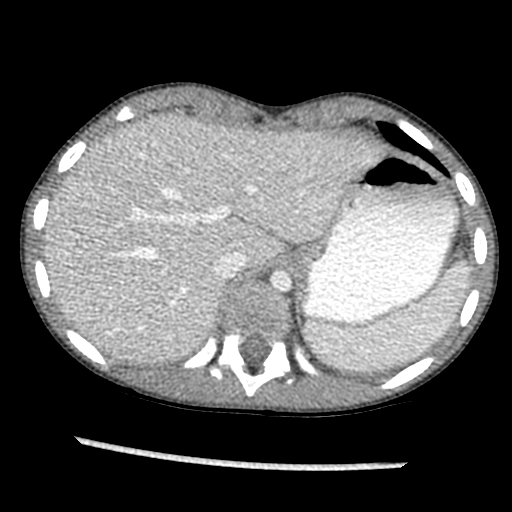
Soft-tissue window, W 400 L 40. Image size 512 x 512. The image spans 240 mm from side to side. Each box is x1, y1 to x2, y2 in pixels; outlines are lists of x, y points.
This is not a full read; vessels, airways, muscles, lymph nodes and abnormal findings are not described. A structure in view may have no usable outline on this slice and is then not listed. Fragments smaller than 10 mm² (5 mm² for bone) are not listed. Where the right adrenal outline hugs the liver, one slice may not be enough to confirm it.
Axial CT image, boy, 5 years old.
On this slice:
- Liver: outline [166, 111, 183, 112, 202, 122, 235, 130, 349, 130, 370, 136, 386, 146, 382, 154, 368, 162, 350, 180, 329, 226, 312, 247, 240, 270, 227, 283, 209, 335, 196, 350, 174, 363, 144, 365, 101, 350, 63, 315, 50, 282, 46, 233, 54, 200, 86, 153, 124, 124]
- Spinal canal: x1=239 y1=335 x2=270 y2=365
- Spleen: outline [462, 260, 467, 262, 468, 277, 453, 320, 438, 339, 407, 362, 378, 373, 351, 372, 323, 360, 307, 342, 304, 326, 310, 321, 363, 329, 401, 312, 426, 296, 451, 264]
- Stomach: outline [387, 152, 403, 154, 426, 164, 442, 177, 453, 194, 458, 221, 439, 272, 419, 295, 370, 323, 349, 324, 312, 317, 304, 306, 305, 267, 324, 244, 353, 180]
- Left lung: outline [384, 122, 396, 126, 423, 147, 438, 161, 443, 169, 439, 169, 420, 156, 394, 145, 385, 137, 380, 129, 379, 125]
- Bones: x1=33 y1=199 x2=48 y2=229; x1=35 y1=261 x2=50 y2=296; x1=58 y1=142 x2=85 y2=171; outline [69, 330, 75, 332, 89, 342, 98, 351, 105, 362, 102, 364, 94, 361, 80, 351, 70, 341, 67, 334]; x1=117 y1=107 x2=133 y2=120; x1=185 y1=338 x2=215 y2=367; x1=211 y1=368 x2=221 y2=378; outline [231, 335, 237, 335, 239, 337, 237, 347, 243, 360, 241, 367, 244, 373, 250, 376, 262, 374, 265, 367, 263, 363, 270, 354, 275, 342, 281, 342, 284, 345, 289, 370, 285, 371, 280, 376, 273, 377, 264, 382, 252, 395, 248, 395, 231, 367, 228, 364, 220, 364, 219, 362, 224, 341, 227, 336]; x1=284 y1=378 x2=291 y2=386; x1=296 y1=349 x2=315 y2=373; outline [425, 358, 431, 358, 432, 361, 421, 373, 393, 388, 382, 387, 386, 382, 401, 371]; x1=400 y1=121 x2=432 y2=148; x1=455 y1=173 x2=474 y2=204; x1=460 y1=290 x2=478 y2=325; x1=473 y1=228 x2=487 y2=263
- Skin surface: outline [169, 82, 206, 84, 267, 104, 289, 104, 337, 92, 366, 93, 400, 106, 439, 133, 478, 181, 493, 217, 498, 243, 497, 282, 491, 303, 477, 330, 457, 357, 433, 378, 391, 401, 348, 413, 304, 417, 220, 413, 175, 407, 103, 379, 75, 360, 45, 326, 24, 282, 20, 263, 20, 225, 24, 206, 49, 161, 89, 119, 130, 92]